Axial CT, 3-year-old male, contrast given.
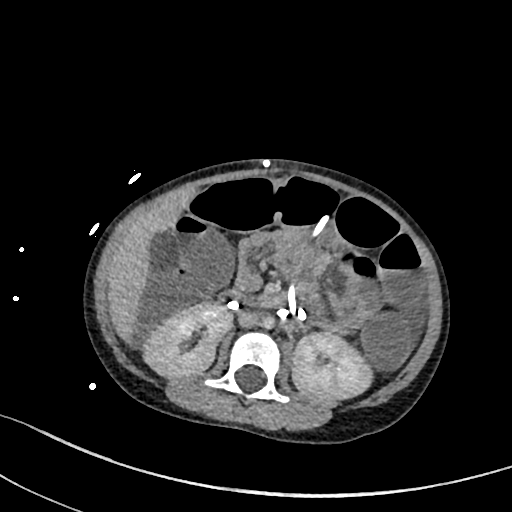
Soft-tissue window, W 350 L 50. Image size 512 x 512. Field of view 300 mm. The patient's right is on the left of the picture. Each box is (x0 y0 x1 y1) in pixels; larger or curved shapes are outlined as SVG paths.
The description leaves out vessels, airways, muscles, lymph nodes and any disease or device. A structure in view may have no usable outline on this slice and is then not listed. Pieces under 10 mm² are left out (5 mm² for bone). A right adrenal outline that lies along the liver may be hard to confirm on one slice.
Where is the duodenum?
Outline M224 289H233L244 294L256 296H290L296 298L310 311L311 321L307 325L296 326L282 323L264 313H236L216 298Z.
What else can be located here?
- Spinal canal: (236 365 264 392)
- Liver: outline M194 186L195 189L172 222L167 227L154 228L147 236L144 248L145 281L126 343L114 327L107 298L108 271L114 254L125 233L136 221L164 200Z
- Gallbladder: (146 229 181 276)
- Small intestine: outline M329 219L343 242L374 259L383 298L382 307L348 335L313 326V314L296 296L294 284L279 274L266 277L255 293L234 286L238 246L243 237L263 230L314 227Z
- Large intestine: outline M290 174L328 182L343 197L352 194L365 196L399 220L413 238L425 269L428 314L423 335L406 361L395 371L383 373L364 353L360 330L385 305L377 267L381 248L359 249L345 242L334 227L333 215L316 225L288 227L278 224L251 233L217 226L216 229L228 238L234 249L233 271L228 282L212 299L189 304L161 321L147 336L140 351L130 350L128 345L148 274L155 278L168 277L182 268V244L172 225L192 195L203 186L223 180L254 175L277 178Z
- Right kidney: outline M205 302L220 303L233 316L232 326L215 347L211 364L203 371L176 377L160 375L142 358L147 340L171 317Z
- Left kidney: outline M315 331H327L340 336L365 359L373 371L371 384L365 391L347 399L328 401L310 397L295 385L292 378V363L296 344L303 336Z
- Bones: outline M246 334H264L275 344L278 352V365L273 376V385L275 390L281 396L286 397L287 400L280 401L273 398L265 399L252 396L263 388L268 381L264 370L254 363H245L234 372L233 377L239 388L238 392L230 391L222 387H214L207 383L208 380H219L228 372L234 345Z
- Skin surface: outline M260 158L312 164L348 174L371 185L414 220L441 262L449 294V330L441 359L413 406L380 431L346 443L303 445L273 441L228 427L189 423L158 412L129 395L109 375L95 352L84 319L83 286L86 268L101 231L136 198L173 178L207 166Z